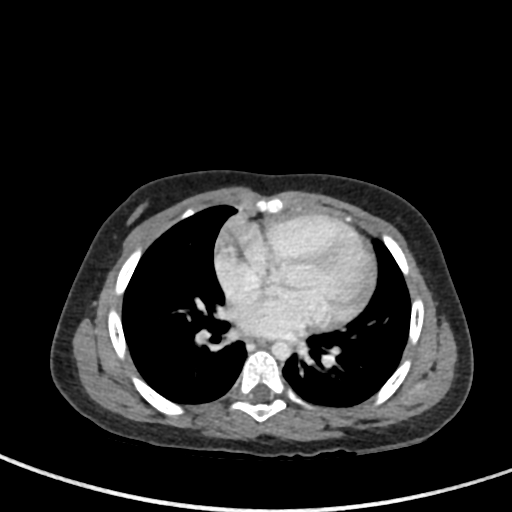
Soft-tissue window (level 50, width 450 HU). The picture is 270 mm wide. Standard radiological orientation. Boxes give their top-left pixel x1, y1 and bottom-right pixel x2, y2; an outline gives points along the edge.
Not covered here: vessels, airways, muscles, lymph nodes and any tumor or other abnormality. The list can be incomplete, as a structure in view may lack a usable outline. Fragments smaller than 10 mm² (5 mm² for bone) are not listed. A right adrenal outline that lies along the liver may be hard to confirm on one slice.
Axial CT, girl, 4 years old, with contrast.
Anatomy:
[{"structure": "spinal canal", "location": ["x1=253 y1=385 x2=269 y2=401"]},
{"structure": "right lung", "location": ["outline [215, 206, 230, 206, 235, 210, 221, 224, 213, 242, 213, 273, 223, 301, 215, 300, 208, 307, 195, 295, 193, 307, 177, 307, 166, 315, 182, 314, 190, 322, 192, 314, 196, 313, 224, 322, 226, 328, 217, 338, 207, 327, 199, 328, 193, 335, 193, 345, 198, 350, 205, 348, 217, 355, 240, 342, 245, 357, 234, 381, 222, 395, 208, 401, 185, 403, 158, 392, 138, 370, 122, 324, 124, 295, 138, 263, 163, 234, 179, 222]"]},
{"structure": "left lung", "location": ["outline [376, 242, 380, 242, 395, 261, 409, 295, 409, 329, 401, 357, 383, 384, 359, 403, 334, 406, 308, 401, 286, 380, 282, 372, 284, 366, 293, 356, 301, 375, 303, 364, 323, 372, 338, 364, 337, 358, 342, 352, 338, 345, 325, 348, 318, 364, 310, 354, 308, 341, 313, 336, 344, 332, 368, 305, 378, 281]"]},
{"structure": "heart", "location": ["outline [298, 214, 324, 214, 337, 218, 365, 237, 375, 261, 375, 286, 358, 313, 338, 328, 300, 339, 250, 335, 235, 324, 228, 311, 226, 294, 216, 271, 216, 255, 257, 221]"]},
{"structure": "thymus", "location": ["outline [238, 214, 242, 214, 247, 218, 249, 222, 248, 227, 243, 233, 235, 239, 214, 251, 216, 239, 223, 226, 231, 217]"]},
{"structure": "esophagus", "location": ["x1=253 y1=338 x2=272 y2=349"]},
{"structure": "nipple region of the right breast", "location": ["x1=125 y1=200 x2=149 y2=225"]},
{"structure": "skeleton", "location": ["outline [112, 311, 115, 312, 118, 316, 123, 332, 125, 348, 122, 357, 120, 357, 116, 352, 109, 334, 108, 318]", "outline [137, 251, 139, 251, 140, 253, 137, 263, 124, 289, 120, 293, 117, 293, 116, 283, 120, 270, 126, 261]", "outline [134, 378, 138, 379, 160, 396, 179, 407, 181, 412, 178, 414, 168, 414, 160, 411, 153, 406, 139, 392, 134, 383]", "outline [276, 400, 281, 400, 285, 404, 285, 407, 262, 421, 258, 421, 245, 411, 232, 407, 237, 402, 244, 402, 252, 406, 258, 404, 265, 404, 269, 406]", "outline [257, 352, 265, 352, 273, 358, 282, 385, 282, 389, 280, 392, 278, 393, 274, 391, 262, 381, 258, 381, 247, 393, 244, 393, 242, 391, 242, 379, 245, 365, 250, 356]", "x1=257 y1=199 x2=282 y2=212", "x1=289 y1=392 x2=302 y2=403", "outline [406, 361, 409, 362, 409, 368, 400, 384, 390, 396, 382, 402, 377, 403, 378, 394, 383, 386]", "outline [384, 236, 387, 236, 393, 240, 401, 250, 408, 266, 407, 273, 405, 273, 401, 269, 386, 245, 384, 241]", "outline [418, 300, 421, 302, 423, 306, 423, 319, 419, 335, 415, 342, 413, 342, 410, 336, 411, 314, 413, 304]"]},
{"structure": "outer skin contour", "location": ["outline [204, 170, 319, 173, 349, 177, 393, 192, 424, 217, 441, 248, 463, 309, 473, 354, 473, 373, 467, 396, 457, 413, 441, 429, 419, 443, 385, 451, 261, 459, 233, 453, 158, 447, 122, 437, 91, 422, 63, 397, 50, 368, 52, 341, 74, 278, 96, 233, 111, 213, 143, 185, 175, 174]"]}]